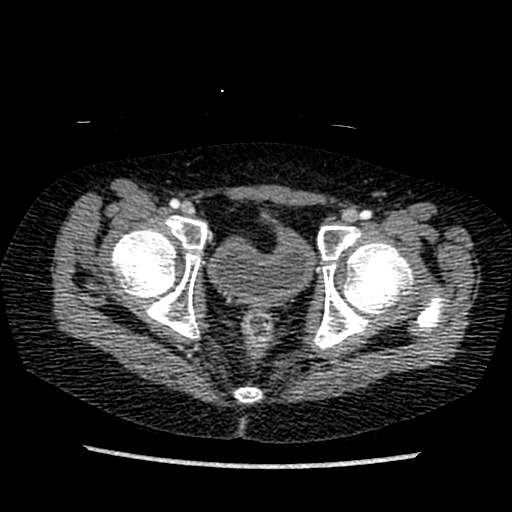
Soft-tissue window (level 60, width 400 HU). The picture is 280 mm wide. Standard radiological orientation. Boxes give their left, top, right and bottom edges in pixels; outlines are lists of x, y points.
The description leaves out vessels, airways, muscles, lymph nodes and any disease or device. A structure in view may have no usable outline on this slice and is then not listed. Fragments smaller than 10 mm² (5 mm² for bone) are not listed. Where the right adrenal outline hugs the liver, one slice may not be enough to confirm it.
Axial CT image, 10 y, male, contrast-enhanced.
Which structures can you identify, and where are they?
Head of the right femur: outline (140, 230) (158, 232) (174, 250) (175, 275) (173, 282) (161, 293) (150, 297) (136, 297) (124, 290) (113, 266) (113, 254) (119, 241) (126, 235)
Bladder: outline (265, 218) (272, 218) (291, 228) (310, 245) (314, 255) (310, 283) (291, 297) (266, 303) (246, 303) (221, 295) (208, 277) (207, 265) (211, 254) (232, 234) (243, 234) (257, 250) (269, 253) (275, 246) (276, 238) (263, 225)
Rectum: left=241, top=307, right=274, bottom=367
Head of the left femur: outline (373, 243) (393, 247) (402, 256) (412, 275) (410, 291) (397, 305) (382, 313) (361, 311) (348, 301) (343, 290) (346, 266) (350, 257) (361, 246); left=417, top=297, right=440, bottom=329
Remaining bones: outline (188, 253) (192, 255) (197, 253) (200, 260) (193, 283) (191, 298) (194, 319) (199, 333) (199, 337) (195, 340) (189, 340) (168, 325) (151, 317) (143, 317) (139, 313) (141, 306) (158, 302) (161, 298) (176, 290) (185, 273) (185, 257); left=165, top=216, right=207, bottom=251; left=234, top=388, right=261, bottom=401; outline (332, 264) (335, 264) (332, 280) (334, 289) (355, 314) (368, 321) (368, 325) (365, 325) (363, 331) (360, 333) (353, 333) (331, 346) (321, 348) (316, 344) (314, 339) (322, 324) (324, 316) (326, 294) (322, 268); left=318, top=225, right=360, bottom=260
Body surface (skin): outline (235, 142) (279, 142) (318, 148) (444, 184) (479, 200) (510, 227) (510, 299) (489, 359) (466, 396) (425, 417) (351, 439) (301, 447) (275, 447) (238, 440) (184, 439) (140, 429) (63, 395) (30, 372) (16, 344) (1, 298) (0, 263) (1, 254) (35, 199) (60, 177) (91, 164)